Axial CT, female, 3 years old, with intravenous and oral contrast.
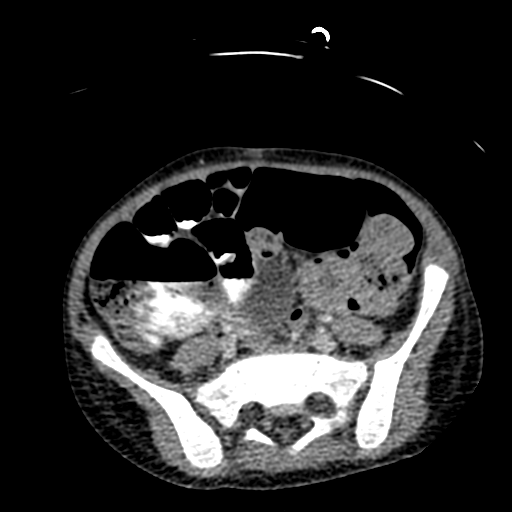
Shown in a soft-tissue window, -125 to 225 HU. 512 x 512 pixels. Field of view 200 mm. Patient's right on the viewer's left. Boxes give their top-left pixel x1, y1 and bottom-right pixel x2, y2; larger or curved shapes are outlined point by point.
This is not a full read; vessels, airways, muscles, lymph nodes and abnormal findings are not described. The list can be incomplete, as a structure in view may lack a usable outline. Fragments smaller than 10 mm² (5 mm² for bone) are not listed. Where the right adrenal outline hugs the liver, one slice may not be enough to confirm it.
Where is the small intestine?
Outline [234, 165, 310, 169, 385, 182, 408, 198, 423, 225, 423, 233, 413, 241, 398, 222, 377, 216, 367, 224, 356, 241, 339, 251, 318, 253, 280, 245, 260, 260, 253, 282, 238, 300, 232, 301, 222, 287, 214, 256, 201, 241, 191, 235, 163, 242, 151, 241, 135, 228, 127, 215, 137, 203, 169, 184].
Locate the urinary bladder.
Outline [278, 263, 288, 266, 293, 273, 294, 294, 291, 305, 286, 315, 276, 325, 268, 328, 256, 327, 250, 324, 243, 315, 242, 305, 244, 299, 260, 273, 268, 266].
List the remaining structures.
Large intestine: outline [120, 220, 150, 244, 187, 239, 204, 249, 213, 264, 225, 303, 223, 316, 213, 326, 179, 339, 167, 339, 150, 354, 134, 353, 122, 347, 97, 314, 88, 292, 88, 271, 94, 249, 104, 233]; outline [379, 219, 393, 222, 410, 243, 421, 245, 413, 281, 403, 302, 381, 318, 316, 311, 308, 323, 289, 326, 288, 315, 297, 292, 292, 264, 294, 254, 315, 258, 339, 254, 352, 247, 371, 223]
Bones: outline [98, 336, 102, 336, 108, 342, 120, 360, 135, 374, 156, 386, 178, 393, 188, 402, 195, 414, 218, 439, 221, 453, 218, 463, 209, 467, 200, 467, 187, 458, 174, 424, 160, 403, 128, 376, 94, 356, 92, 345]; outline [301, 353, 324, 354, 347, 363, 361, 362, 367, 374, 343, 406, 321, 390, 311, 391, 299, 404, 266, 406, 250, 400, 240, 406, 229, 426, 221, 421, 222, 416, 218, 418, 212, 413, 213, 409, 197, 401, 198, 389, 217, 379, 232, 364, 250, 357]; x1=246 y1=428 x2=271 y2=443; outline [339, 412, 344, 413, 345, 419, 343, 421, 338, 422, 333, 420, 329, 425, 330, 428, 328, 431, 316, 436, 296, 452, 294, 453, 291, 451, 292, 446, 310, 432, 315, 426, 316, 423, 314, 418, 331, 420]; outline [430, 265, 437, 266, 447, 274, 444, 288, 432, 314, 402, 365, 396, 384, 389, 427, 384, 439, 374, 447, 362, 447, 356, 433, 358, 416, 371, 388, 374, 366, 378, 361, 392, 356, 408, 339, 421, 309, 424, 275]
Skin surface: outline [206, 148, 297, 148, 356, 158, 410, 188, 445, 221, 461, 251, 477, 304, 483, 332, 483, 361, 477, 382, 465, 402, 422, 449, 388, 465, 311, 485, 273, 491, 192, 489, 169, 483, 140, 469, 117, 453, 92, 428, 76, 402, 64, 359, 62, 294, 72, 261, 92, 229, 121, 198, 167, 164]